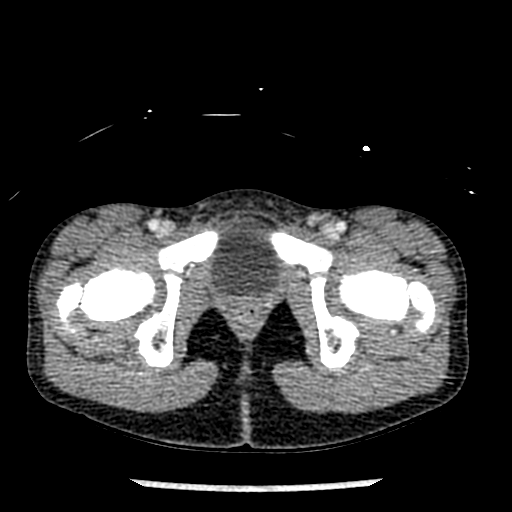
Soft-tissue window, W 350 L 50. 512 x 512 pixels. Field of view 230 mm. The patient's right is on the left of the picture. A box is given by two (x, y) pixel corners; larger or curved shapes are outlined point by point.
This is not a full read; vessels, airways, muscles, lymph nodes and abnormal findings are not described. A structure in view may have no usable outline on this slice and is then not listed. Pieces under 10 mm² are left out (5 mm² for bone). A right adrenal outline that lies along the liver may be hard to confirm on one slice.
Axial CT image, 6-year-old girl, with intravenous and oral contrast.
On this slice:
- Urinary bladder: outline (235, 222) (258, 225) (271, 242) (279, 260) (280, 271) (277, 281) (268, 289) (257, 293) (224, 295) (210, 284) (208, 267) (218, 236) (227, 225)
- Rectum: outline (248, 297) (256, 298) (259, 300) (262, 304) (263, 310) (261, 316) (254, 325) (249, 328) (242, 328) (233, 323) (229, 312) (229, 305) (236, 298)
- Right proximal femur: outline (121, 270) (140, 271) (150, 280) (150, 299) (139, 311) (116, 319) (97, 320) (88, 316) (77, 304) (68, 316) (63, 317) (59, 314) (59, 297) (71, 285) (95, 279) (108, 272)
- Left proximal femur: outline (368, 272) (395, 276) (421, 286) (428, 293) (432, 302) (430, 323) (421, 331) (416, 326) (422, 317) (415, 311) (410, 311) (397, 319) (385, 319) (348, 305) (340, 293) (342, 283) (347, 278)
- Other bones: outline (169, 273) (181, 279) (179, 284) (178, 306) (176, 308) (172, 331) (173, 354) (172, 359) (166, 366) (151, 366) (139, 352) (140, 341) (134, 335) (143, 321) (163, 309) (167, 298) (167, 287) (164, 276); outline (205, 231) (212, 231) (216, 235) (216, 240) (210, 254) (204, 260) (198, 262) (189, 261) (182, 267) (180, 272) (171, 268) (163, 269) (160, 266) (159, 252) (161, 250); outline (280, 232) (326, 250) (332, 257) (331, 264) (325, 271) (310, 273) (308, 268) (301, 263) (290, 264) (286, 262) (280, 257) (273, 243) (273, 236); outline (318, 276) (325, 278) (323, 293) (328, 313) (332, 317) (339, 316) (351, 322) (359, 334) (354, 340) (354, 351) (350, 355) (350, 358) (338, 368) (329, 368) (321, 361) (319, 330) (311, 301) (312, 292) (310, 285) (312, 279)
- Skin surface: outline (235, 189) (263, 190) (326, 208) (390, 206) (420, 215) (441, 229) (461, 259) (467, 285) (469, 359) (465, 378) (456, 394) (440, 407) (363, 441) (299, 453) (246, 449) (207, 452) (165, 447) (115, 433) (52, 405) (34, 382) (26, 356) (29, 276) (34, 258) (49, 233) (66, 218) (103, 204) (177, 206)